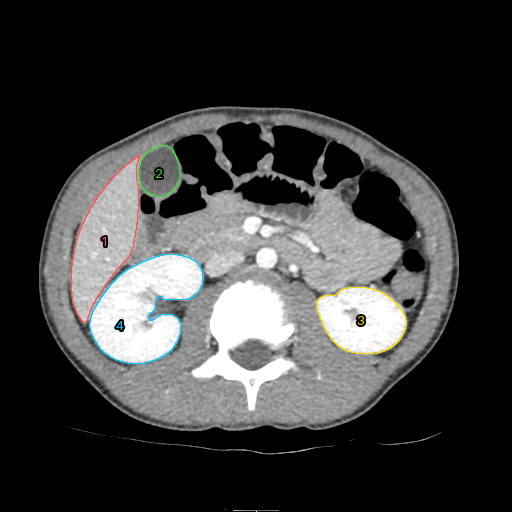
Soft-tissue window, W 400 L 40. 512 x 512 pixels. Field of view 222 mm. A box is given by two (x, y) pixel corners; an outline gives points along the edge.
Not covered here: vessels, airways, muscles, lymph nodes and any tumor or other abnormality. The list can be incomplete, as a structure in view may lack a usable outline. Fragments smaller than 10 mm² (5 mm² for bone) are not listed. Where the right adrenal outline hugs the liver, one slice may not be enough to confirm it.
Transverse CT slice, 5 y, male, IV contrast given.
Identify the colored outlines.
1: liver
2: gallbladder
3: left kidney
4: right kidney
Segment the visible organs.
Spinal canal: outline (249, 342) (260, 342) (266, 345) (271, 353) (266, 363) (257, 369) (245, 368) (237, 361) (235, 357) (238, 349)
Liver: outline (138, 155) (138, 212) (133, 247) (129, 257) (102, 289) (87, 320) (83, 322) (76, 313) (71, 295) (71, 265) (76, 239) (99, 193) (122, 167)
Gallbladder: outline (161, 145) (167, 145) (173, 150) (179, 165) (180, 174) (179, 180) (171, 192) (163, 196) (156, 196) (146, 192) (140, 185) (138, 168) (142, 157) (149, 150)
Pancreas: (218, 227)-(250, 241)
Duodenum: outline (207, 234) (229, 236) (241, 242) (247, 242) (256, 236) (265, 240) (278, 235) (283, 236) (294, 242) (302, 250) (303, 258) (299, 262) (288, 262) (283, 258) (274, 245) (262, 244) (252, 251) (245, 251) (238, 248) (224, 249) (213, 253) (204, 261) (200, 261) (190, 255) (187, 250) (199, 237)
Small intestine: outline (262, 172) (276, 174) (315, 190) (337, 193) (356, 221) (379, 230) (402, 245) (399, 257) (367, 283) (347, 284) (334, 292) (325, 292) (306, 283) (299, 265) (304, 260) (305, 247) (318, 258) (330, 262) (333, 258) (324, 254) (306, 227) (270, 213) (253, 211) (243, 218) (240, 226) (224, 226) (214, 233) (203, 233) (182, 252) (168, 245) (181, 224) (210, 208) (211, 197) (228, 192) (239, 180)
Large intestine: outline (236, 121) (259, 122) (266, 131) (277, 124) (297, 126) (350, 147) (364, 161) (379, 166) (397, 183) (404, 203) (416, 218) (415, 235) (409, 241) (400, 241) (380, 228) (358, 220) (351, 207) (355, 194) (351, 185) (340, 184) (332, 190) (319, 189) (266, 170) (240, 177) (228, 190) (210, 195) (208, 207) (176, 226) (158, 253) (129, 263) (138, 232) (140, 194) (164, 198) (172, 194) (181, 181) (182, 169) (173, 143) (188, 134) (204, 133); outline (413, 245) (420, 246) (424, 250) (427, 269) (420, 298) (416, 306) (407, 311) (391, 295) (374, 283) (399, 261) (405, 248)
Right kidney: outline (163, 254) (187, 256) (195, 260) (202, 271) (202, 284) (194, 296) (165, 300) (158, 296) (155, 308) (148, 316) (150, 320) (160, 314) (176, 316) (180, 322) (177, 342) (168, 353) (152, 361) (127, 363) (116, 360) (99, 348) (91, 334) (89, 322) (92, 311) (122, 272)
Left kidney: outline (348, 287) (378, 290) (398, 305) (405, 316) (406, 325) (401, 338) (393, 346) (377, 353) (356, 353) (341, 348) (330, 338) (318, 314) (316, 302) (324, 295) (334, 295)
Skeleton: outline (247, 281) (266, 286) (277, 294) (282, 303) (283, 321) (293, 327) (291, 334) (276, 345) (252, 337) (228, 350) (229, 357) (235, 363) (251, 371) (279, 358) (291, 363) (276, 378) (259, 386) (252, 408) (248, 405) (246, 390) (241, 382) (218, 374) (209, 377) (194, 374) (219, 349) (210, 330) (210, 319) (220, 294) (230, 284)
Outer skin contour: outline (203, 108) (297, 110) (348, 124) (420, 169) (435, 184) (448, 206) (457, 239) (458, 275) (455, 298) (445, 327) (430, 351) (412, 370) (371, 408) (348, 422) (325, 429) (258, 428) (237, 431) (176, 431) (150, 425) (127, 415) (103, 397) (70, 362) (50, 331) (40, 300) (39, 260) (48, 217) (64, 183) (81, 163) (102, 148) (166, 118)